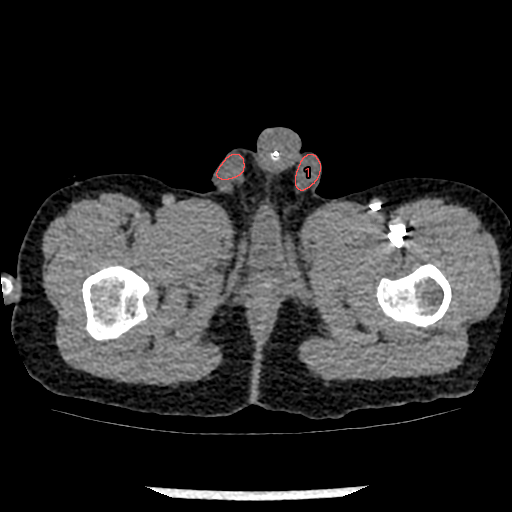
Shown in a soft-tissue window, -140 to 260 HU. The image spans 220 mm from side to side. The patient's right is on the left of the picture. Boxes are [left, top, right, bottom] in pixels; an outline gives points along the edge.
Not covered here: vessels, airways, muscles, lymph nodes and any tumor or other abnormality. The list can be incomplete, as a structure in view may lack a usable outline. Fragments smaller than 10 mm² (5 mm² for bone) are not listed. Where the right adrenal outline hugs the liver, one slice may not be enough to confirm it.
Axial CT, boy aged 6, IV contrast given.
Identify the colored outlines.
1: gonads (testes)
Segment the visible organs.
Gonads (testes): [216, 154, 244, 179]; [295, 154, 320, 190]
Skeleton: outline 111,266 121,266 132,271 148,285 149,290 142,297 147,316 117,337 98,340 86,329 87,315 82,286 88,277; outline 426,264 435,266 450,285 451,298 444,314 426,326 408,321 397,321 387,315 376,295 380,281 383,278 396,280 405,277
Outer skin contour: outline 270,130 291,133 310,152 319,156 323,166 321,182 333,194 350,194 402,178 438,178 459,182 482,192 510,216 511,272 507,298 510,307 475,384 465,393 450,399 359,411 335,419 310,419 258,408 223,417 154,415 68,397 45,387 24,362 10,313 1,301 1,274 14,264 28,227 45,200 69,184 107,174 137,174 181,188 199,188 210,180 228,155